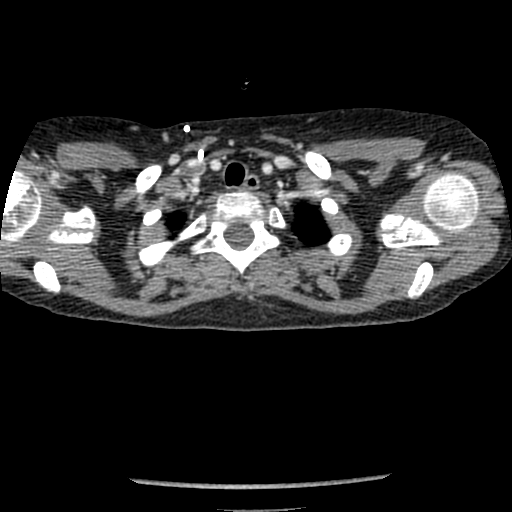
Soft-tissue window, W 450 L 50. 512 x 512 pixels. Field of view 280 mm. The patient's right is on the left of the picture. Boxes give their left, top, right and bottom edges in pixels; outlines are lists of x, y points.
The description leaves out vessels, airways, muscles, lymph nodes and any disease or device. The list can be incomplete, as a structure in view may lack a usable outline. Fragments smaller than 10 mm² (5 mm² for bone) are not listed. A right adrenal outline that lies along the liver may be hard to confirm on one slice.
CT, axial slice, girl aged 9.
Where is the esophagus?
At left=240, top=174, right=259, bottom=190.
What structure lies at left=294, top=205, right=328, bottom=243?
Left lung.
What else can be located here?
- Spinal canal: left=226, top=223, right=252, bottom=248
- Right lung: left=169, top=213, right=184, bottom=228
- Bones: left=2, top=172, right=41, bottom=241; left=34, top=261, right=60, bottom=291; left=49, top=207, right=95, bottom=243; left=136, top=165, right=161, bottom=192; outline (160, 242) (174, 243) (165, 252) (158, 262) (152, 265) (146, 265) (143, 263) (139, 255) (141, 250) (151, 244); left=143, top=209, right=161, bottom=226; left=179, top=215, right=205, bottom=239; outline (244, 192) (253, 196) (259, 202) (263, 210) (259, 217) (263, 222) (263, 227) (279, 242) (275, 247) (268, 248) (258, 255) (241, 272) (216, 251) (195, 253) (191, 248) (204, 240) (211, 231) (212, 222) (215, 221) (218, 199) (225, 194) with a hole (235, 215) (254, 218) (250, 224) (254, 239) (245, 249) (240, 251) (232, 249) (226, 243) (222, 234) (227, 223); left=269, top=208, right=285, bottom=227; left=305, top=152, right=330, bottom=179; left=321, top=197, right=338, bottom=214; left=328, top=233, right=351, bottom=255; left=381, top=214, right=439, bottom=248; outline (424, 262) (430, 264) (433, 270) (430, 282) (424, 290) (418, 295) (409, 296) (408, 290) (413, 282) (417, 269); left=424, top=174, right=479, bottom=230
- Skin surface: outline (358, 107) (452, 118) (482, 141) (495, 167) (510, 212) (510, 264) (439, 311) (405, 322) (353, 327) (265, 331) (170, 329) (65, 316) (22, 301) (1, 288) (1, 208) (26, 143) (42, 122) (63, 116) (107, 116) (151, 126) (168, 126) (189, 121)